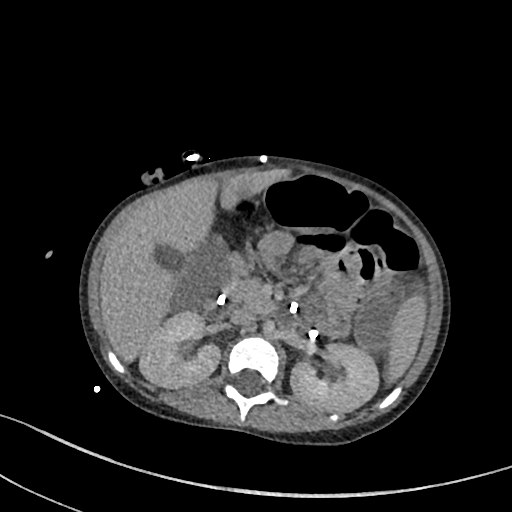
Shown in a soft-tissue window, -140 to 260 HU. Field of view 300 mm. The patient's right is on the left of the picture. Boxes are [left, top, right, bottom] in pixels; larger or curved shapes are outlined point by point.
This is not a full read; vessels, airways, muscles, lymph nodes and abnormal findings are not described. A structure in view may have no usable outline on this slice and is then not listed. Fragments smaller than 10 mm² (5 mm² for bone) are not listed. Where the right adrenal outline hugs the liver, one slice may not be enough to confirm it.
CT, axial slice, male, 3 years old, contrast given.
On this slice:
| Label | Position |
|---|---|
| Spinal canal | [234, 369, 264, 395] |
| Liver | outline 211,178 218,183 214,212 199,242 189,251 162,239 149,245 151,264 175,279 172,303 167,314 143,342 137,357 126,363 112,347 101,314 101,270 110,241 125,218 143,203; outline 277,168 288,168 290,172 232,205 226,207 222,205 220,200 220,189 224,179 237,174 |
| Gallbladder | [151, 241, 185, 274] |
| Spleen | [386, 295, 427, 384] |
| Pancreas | [232, 277, 279, 312] |
| Duodenum | outline 244,244 248,245 253,253 254,266 236,281 229,293 232,303 231,313 223,320 215,322 208,321 204,316 204,307 208,298 214,289 229,275 232,250; [277, 298, 312, 334] |
| Small intestine | outline 270,228 337,231 358,246 377,249 384,273 360,295 346,339 328,339 313,326 312,306 302,297 311,287 310,282 289,283 264,265 258,240 |
| Large intestine | outline 214,230 218,231 228,243 229,265 227,274 210,290 203,303 201,313 193,309 183,309 171,314 177,280 184,270 187,255; outline 302,172 326,176 363,190 375,204 391,211 399,225 419,245 426,288 423,293 414,293 400,302 380,362 354,338 359,301 363,293 386,272 376,246 355,243 345,231 279,226 268,218 263,207 245,222 236,221 229,215 232,206 250,196 260,197 268,186 |
| Right kidney | outline 187,311 203,318 205,332 201,338 181,340 177,343 183,357 186,360 195,359 198,356 197,350 207,344 216,345 221,356 215,369 198,383 177,389 162,387 149,381 142,374 139,360 150,337 168,319 |
| Left kidney | outline 335,342 348,342 366,352 374,360 379,375 375,394 361,406 344,413 325,411 309,405 294,393 290,384 291,369 300,359 310,362 322,380 328,382 339,380 344,371 326,361 321,355 326,345 |
| Bones | [109, 354, 122, 371]; outline 228,386 234,388 240,395 245,398 251,398 267,392 271,393 273,396 264,403 256,403 252,405 244,416 242,416 237,402 233,398 228,396 226,393 226,388; [229, 338, 277, 380]; [381, 389, 399, 407] |
| Skin surface | outline 253,155 284,156 324,164 353,172 381,185 421,221 445,266 450,295 449,326 441,355 429,380 416,399 392,422 344,445 289,445 239,431 193,427 151,415 110,385 84,333 79,302 82,262 90,240 110,211 138,188 169,180 191,166 |